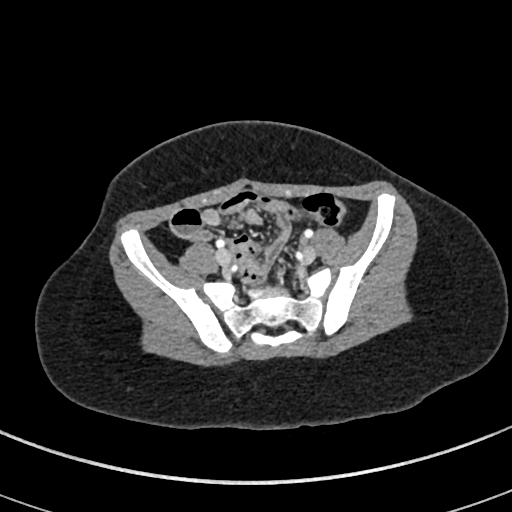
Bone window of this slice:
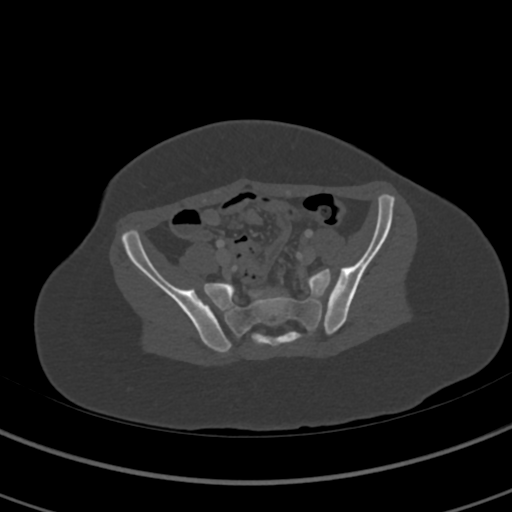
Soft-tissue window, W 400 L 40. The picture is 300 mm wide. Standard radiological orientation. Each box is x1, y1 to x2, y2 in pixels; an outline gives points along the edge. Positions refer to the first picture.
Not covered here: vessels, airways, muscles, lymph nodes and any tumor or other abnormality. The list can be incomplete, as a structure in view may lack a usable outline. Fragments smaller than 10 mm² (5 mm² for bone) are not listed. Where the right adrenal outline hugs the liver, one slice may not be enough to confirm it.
CT, axial slice, 6 y, female, contrast given.
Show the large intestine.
At x1=190 y1=230 x2=213 y2=241; outline [318, 192, 331, 192, 343, 202, 345, 206, 345, 215, 338, 226, 329, 227, 309, 217, 304, 217, 296, 222, 292, 221, 287, 216, 286, 211, 290, 206, 296, 206, 305, 196].
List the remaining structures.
Small intestine: outline [243, 189, 289, 202, 284, 212, 292, 229, 264, 283, 252, 288, 240, 279, 238, 266, 226, 238, 234, 238, 245, 232, 256, 243, 269, 245, 282, 230, 276, 224, 272, 211, 249, 202, 243, 209, 253, 208, 262, 218, 262, 225, 247, 223, 240, 219, 236, 212, 223, 214, 219, 218, 219, 225, 205, 224, 187, 239, 175, 235, 169, 225, 171, 215, 180, 208, 218, 208, 224, 200]
Bones: outline [132, 229, 137, 231, 146, 255, 161, 276, 181, 289, 193, 288, 196, 295, 209, 306, 223, 334, 231, 344, 226, 351, 217, 351, 205, 344, 192, 321, 177, 303, 130, 260, 121, 236, 124, 232]; outline [326, 269, 330, 272, 330, 281, 324, 292, 317, 298, 321, 304, 321, 316, 312, 330, 296, 319, 288, 318, 276, 324, 256, 323, 237, 336, 225, 321, 224, 313, 227, 311, 220, 309, 204, 291, 206, 283, 229, 283, 234, 289, 231, 301, 239, 308, 249, 306, 257, 299, 268, 297, 283, 296, 296, 301, 302, 298, 305, 300, 311, 296, 308, 281]; outline [290, 331, 295, 331, 301, 335, 291, 342, 280, 343, 277, 345, 265, 343, 259, 344, 252, 338, 252, 334, 254, 333, 259, 333, 264, 336, 275, 338]; outline [382, 194, 389, 194, 395, 198, 388, 234, 361, 276, 346, 320, 335, 331, 328, 334, 323, 324, 330, 292, 340, 274, 340, 268, 353, 265, 367, 249, 376, 225, 378, 197]
Skin surface: outline [232, 120, 284, 122, 330, 135, 369, 154, 465, 213, 491, 245, 510, 289, 510, 325, 492, 358, 473, 374, 404, 411, 338, 425, 278, 431, 159, 427, 104, 415, 64, 396, 46, 375, 36, 345, 35, 310, 44, 284, 85, 238, 94, 224, 108, 186, 126, 165, 174, 136, 208, 124]